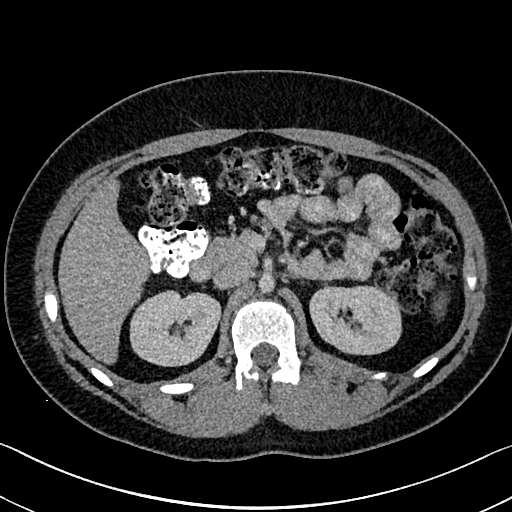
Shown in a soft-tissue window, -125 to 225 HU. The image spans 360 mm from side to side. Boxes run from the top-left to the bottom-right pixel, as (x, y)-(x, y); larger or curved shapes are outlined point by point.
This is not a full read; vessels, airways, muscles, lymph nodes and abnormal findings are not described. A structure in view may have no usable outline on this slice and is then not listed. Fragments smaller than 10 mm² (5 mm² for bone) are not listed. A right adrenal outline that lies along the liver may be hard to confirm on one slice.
Axial CT image, boy aged 13, with contrast.
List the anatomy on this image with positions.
- Vertebral canal: (252, 342)-(277, 368)
- Liver: outline (115, 178) (121, 182) (117, 216) (146, 251) (150, 268) (137, 303) (122, 322) (117, 360) (112, 365) (105, 365) (93, 358) (74, 334) (60, 295) (59, 266) (66, 237) (77, 215) (97, 190)
- Spleen: (429, 283)-(452, 324)
- Pancreas: (206, 228)-(258, 269)
- Duodenum: (189, 258)-(219, 282)
- Small bowel: outline (369, 173) (385, 179) (399, 198) (400, 208) (390, 223) (400, 235) (400, 247) (392, 253) (379, 254) (372, 262) (371, 275) (366, 281) (293, 277) (284, 252) (284, 240) (256, 202) (287, 193) (308, 197) (327, 195) (335, 201) (340, 196) (334, 183) (339, 177) (349, 175) (358, 178) with a hole (364, 207) (371, 219) (369, 236) (349, 231) (344, 241) (343, 258) (338, 256) (327, 262) (317, 248) (304, 258) (295, 258) (289, 252) (293, 235) (285, 226) (297, 213) (317, 224) (338, 220) (351, 222) (359, 217)
- Large bowel: outline (165, 160) (178, 164) (185, 176) (202, 176) (209, 182) (212, 191) (211, 200) (194, 211) (207, 227) (209, 239) (204, 252) (187, 262) (188, 272) (182, 278) (165, 271) (153, 273) (150, 256) (138, 237) (139, 229) (148, 220) (139, 209) (146, 195) (142, 176); outline (296, 143) (322, 151) (343, 153) (350, 160) (348, 169) (328, 188) (317, 194) (301, 193) (291, 183) (279, 191) (252, 187) (245, 195) (237, 197) (219, 191) (218, 179) (224, 167) (218, 159) (218, 153) (224, 147) (235, 145) (241, 149) (250, 149) (258, 145) (287, 146); outline (413, 191) (421, 192) (431, 200) (441, 222) (454, 232) (459, 252) (456, 282) (453, 284) (442, 279) (429, 294) (423, 311) (412, 315) (405, 313) (386, 291) (374, 284) (373, 279) (379, 269) (414, 255) (413, 248) (392, 225) (392, 220) (407, 205)
- Left adrenal: (296, 280)-(311, 285)
- Right kidney: outline (167, 290) (178, 292) (180, 299) (190, 293) (207, 294) (221, 308) (217, 325) (203, 353) (182, 366) (152, 363) (136, 354) (130, 341) (130, 321) (134, 312) (146, 300)
- Left kidney: outline (361, 285) (371, 286) (389, 296) (401, 315) (399, 339) (391, 348) (381, 353) (360, 355) (337, 349) (320, 336) (310, 314) (310, 299) (317, 290) (327, 286)
- Bone: (45, 294)-(57, 319); (92, 368)-(111, 385); (161, 383)-(192, 393); outline (255, 302) (272, 302) (280, 305) (293, 322) (295, 351) (299, 361) (299, 379) (294, 384) (275, 381) (272, 378) (272, 375) (281, 368) (278, 363) (280, 352) (274, 344) (264, 340) (257, 343) (249, 353) (252, 365) (247, 372) (250, 375) (256, 372) (257, 378) (248, 378) (242, 372) (242, 386) (240, 389) (236, 387) (238, 358) (234, 349) (232, 326) (237, 313) (246, 305); (414, 358)-(437, 376); (468, 278)-(475, 286)
- Body surface (skin): outline (230, 70) (300, 70) (330, 74) (377, 86) (412, 102) (443, 123) (475, 155) (510, 211) (510, 342) (479, 386) (454, 411) (427, 429) (376, 449) (343, 457) (316, 459) (273, 453) (237, 461) (187, 461) (134, 447) (94, 431) (52, 400) (22, 362) (2, 305) (2, 258) (16, 210) (37, 172) (68, 136) (123, 98) (171, 80)